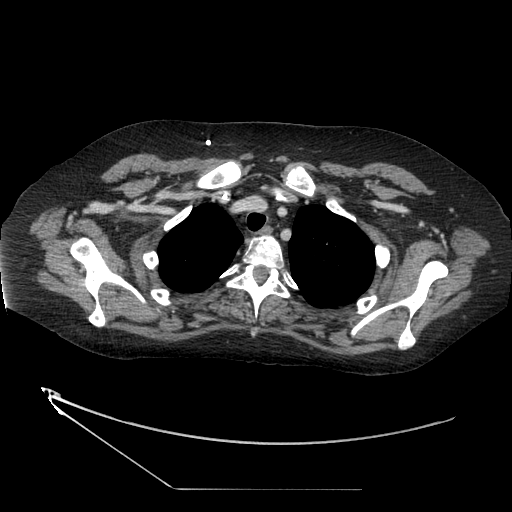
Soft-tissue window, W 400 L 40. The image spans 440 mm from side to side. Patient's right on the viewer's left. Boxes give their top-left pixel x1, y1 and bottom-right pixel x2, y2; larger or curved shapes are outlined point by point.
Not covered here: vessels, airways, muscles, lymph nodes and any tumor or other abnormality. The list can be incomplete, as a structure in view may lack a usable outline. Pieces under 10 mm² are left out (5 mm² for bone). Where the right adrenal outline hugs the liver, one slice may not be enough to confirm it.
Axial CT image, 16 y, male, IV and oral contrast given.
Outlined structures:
- Vertebral canal: x1=253 y1=265 x2=268 y2=285
- Right lung: outline [203, 204, 219, 207, 232, 220, 243, 239, 226, 269, 209, 286, 200, 291, 179, 291, 167, 285, 160, 274, 158, 247, 175, 226]
- Left lung: outline [313, 205, 350, 220, 373, 247, 371, 281, 362, 293, 342, 305, 313, 305, 292, 276, 288, 243, 294, 220, 303, 206]
- Esophagus: x1=260 y1=228 x2=271 y2=234
- Bone: outline [81, 238, 87, 238, 90, 240, 101, 254, 108, 269, 132, 286, 144, 299, 143, 302, 140, 301, 130, 290, 123, 286, 111, 282, 102, 282, 98, 290, 98, 301, 104, 314, 105, 322, 101, 326, 93, 324, 88, 319, 95, 309, 96, 300, 86, 288, 81, 285, 83, 282, 81, 281, 86, 276, 86, 271, 83, 264, 74, 258, 70, 252, 72, 244]; x1=143 y1=251 x2=158 y2=269; x1=151 y1=289 x2=169 y2=305; outline [188, 206, 191, 206, 189, 213, 175, 225, 165, 230, 163, 227, 164, 224, 172, 218, 180, 218, 184, 214, 185, 209]; x1=198 y1=161 x2=241 y2=188; x1=220 y1=264 x2=239 y2=277; outline [263, 235, 271, 236, 278, 243, 284, 267, 297, 288, 295, 289, 288, 285, 284, 276, 279, 272, 277, 278, 287, 290, 289, 296, 281, 297, 275, 294, 268, 294, 260, 302, 256, 315, 251, 295, 244, 289, 228, 287, 226, 284, 245, 271, 246, 266, 249, 265, 244, 261, 248, 255, 248, 245, 253, 238] with a hole [256, 270, 261, 271, 267, 278, 261, 286, 253, 277, 253, 273]; x1=285 y1=165 x2=315 y2=196; outline [326, 203, 336, 208, 343, 209, 352, 215, 355, 218, 355, 221, 344, 215, 332, 211, 326, 205]; outline [431, 261, 441, 262, 447, 268, 448, 274, 445, 277, 434, 280, 430, 284, 425, 302, 411, 317, 409, 321, 410, 331, 415, 338, 412, 345, 405, 348, 398, 346, 400, 334, 407, 325, 410, 317, 409, 308, 405, 305, 398, 305, 386, 310, 359, 329, 354, 335, 351, 333, 352, 329, 368, 314, 384, 306, 396, 303, 409, 297, 415, 291, 422, 268]; x1=357 y1=295 x2=376 y2=314; x1=375 y1=245 x2=389 y2=267
- Body surface (skin): outline [147, 120, 364, 126, 395, 132, 428, 146, 479, 181, 493, 195, 509, 220, 511, 272, 505, 305, 427, 363, 410, 371, 386, 375, 215, 358, 115, 359, 87, 351, 10, 310, 1, 294, 1, 225, 20, 195, 47, 170, 98, 138]